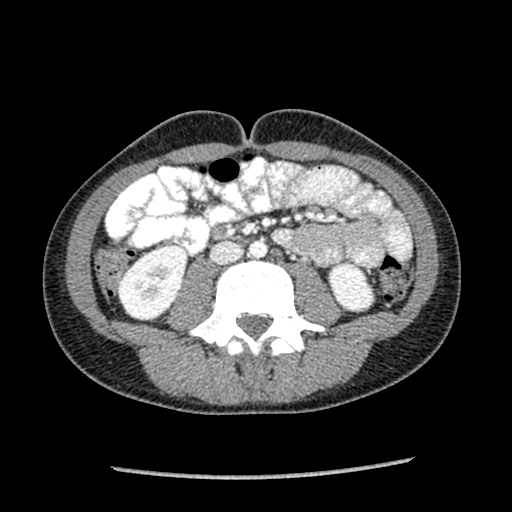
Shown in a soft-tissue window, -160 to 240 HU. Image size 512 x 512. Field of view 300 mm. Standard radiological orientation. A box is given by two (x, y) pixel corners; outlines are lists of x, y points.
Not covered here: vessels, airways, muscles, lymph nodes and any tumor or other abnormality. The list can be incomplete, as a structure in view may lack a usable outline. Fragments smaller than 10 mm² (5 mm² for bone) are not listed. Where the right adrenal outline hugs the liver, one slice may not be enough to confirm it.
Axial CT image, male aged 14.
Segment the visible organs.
| Organ or tissue | Where |
|---|---|
| Large bowel | outline (102, 231) (104, 231) (113, 241) (126, 243) (136, 251) (134, 259) (116, 282) (115, 298) (111, 303) (107, 303) (102, 294) (92, 258) (94, 241) (96, 236); outline (227, 156) (234, 157) (237, 160) (241, 171) (240, 176) (236, 180) (223, 183) (214, 181) (206, 173) (206, 166) (210, 162); outline (386, 255) (390, 256) (401, 264) (410, 266) (414, 272) (411, 284) (406, 293) (399, 301) (395, 303) (388, 303) (384, 301) (378, 293) (379, 264) (383, 257) |
| Small bowel | outline (256, 157) (304, 167) (332, 164) (354, 171) (364, 182) (384, 191) (407, 219) (413, 241) (411, 257) (402, 261) (385, 253) (374, 267) (347, 260) (320, 266) (273, 240) (271, 233) (278, 228) (337, 225) (352, 220) (332, 207) (313, 204) (283, 207) (214, 225) (204, 248) (194, 255) (173, 239) (139, 248) (127, 237) (114, 237) (106, 228) (106, 213) (115, 199) (131, 184) (156, 172) (163, 164) (188, 167) (217, 184) (229, 185) (240, 179) (244, 162) |
| Right kidney | outline (169, 245) (180, 246) (186, 252) (186, 264) (179, 289) (169, 307) (159, 316) (147, 320) (136, 319) (126, 312) (120, 301) (118, 295) (120, 281) (139, 259) |
| Duodenum | (212, 230)-(244, 241) |
| Left kidney | outline (341, 265) (349, 265) (357, 268) (365, 278) (373, 295) (373, 300) (368, 307) (360, 310) (347, 309) (343, 307) (337, 299) (329, 280) (329, 274) (333, 268) |
| Bone | outline (253, 261) (282, 268) (293, 287) (296, 313) (323, 328) (322, 331) (302, 329) (299, 332) (302, 349) (276, 355) (272, 352) (271, 344) (277, 337) (260, 339) (274, 319) (268, 313) (242, 312) (235, 319) (236, 324) (258, 344) (255, 353) (241, 337) (233, 335) (228, 340) (229, 343) (235, 341) (241, 345) (241, 351) (231, 354) (227, 344) (219, 346) (215, 341) (209, 343) (192, 334) (191, 331) (212, 314) (223, 276) (235, 267) (249, 266) |
| Body surface (skin) | outline (291, 108) (325, 114) (366, 135) (416, 172) (443, 204) (457, 238) (461, 284) (454, 320) (440, 347) (412, 374) (381, 391) (335, 407) (302, 413) (188, 413) (125, 397) (86, 376) (66, 356) (54, 337) (42, 291) (46, 244) (67, 201) (123, 148) (172, 116) (210, 110) (250, 124) (269, 112) |